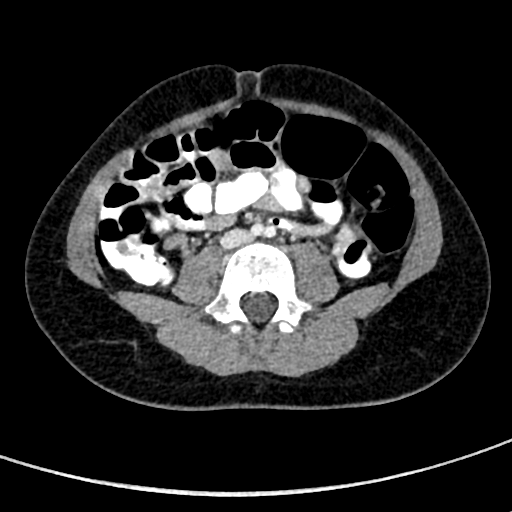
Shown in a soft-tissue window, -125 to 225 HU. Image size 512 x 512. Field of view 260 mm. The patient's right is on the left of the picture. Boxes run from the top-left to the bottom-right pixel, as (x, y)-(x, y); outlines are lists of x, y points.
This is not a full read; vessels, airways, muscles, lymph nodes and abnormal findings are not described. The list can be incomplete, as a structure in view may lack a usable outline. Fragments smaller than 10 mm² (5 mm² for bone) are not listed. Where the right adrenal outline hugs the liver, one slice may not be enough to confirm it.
Axial CT, female aged 5, contrast given.
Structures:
[{"structure": "small bowel", "location": ["outline (249, 99) (269, 100) (286, 111) (287, 116) (275, 138) (277, 154) (283, 165) (298, 176) (331, 183) (340, 190) (356, 230) (370, 246) (367, 275) (351, 279) (339, 270) (330, 251) (332, 233) (301, 237) (272, 225) (270, 214) (260, 209) (245, 209) (235, 224) (223, 231) (169, 230) (159, 234) (145, 206) (136, 200) (123, 203) (113, 214) (98, 216) (110, 184) (140, 146) (164, 132) (179, 132) (205, 125) (210, 129) (216, 146) (225, 152) (237, 137) (225, 113)"]},
{"structure": "large bowel", "location": ["outline (128, 204) (138, 204) (144, 209) (157, 237) (159, 250) (174, 266) (173, 277) (162, 286) (137, 283) (128, 274) (113, 267) (99, 247) (97, 226) (100, 220) (114, 217)", "(212, 118)-(234, 149)", "outline (300, 112) (353, 122) (384, 144) (397, 158) (410, 182) (416, 204) (411, 233) (399, 251) (384, 256) (374, 249) (357, 226) (363, 209) (348, 194) (341, 180) (309, 177) (285, 163) (279, 151) (280, 134) (292, 115)"]},
{"structure": "bone", "location": ["outline (253, 244) (276, 248) (289, 258) (295, 295) (306, 308) (287, 331) (283, 330) (274, 318) (278, 300) (270, 291) (247, 291) (240, 297) (239, 307) (244, 315) (243, 320) (224, 322) (206, 311) (206, 305) (212, 303) (221, 293) (224, 273) (231, 257)"]},
{"structure": "body surface (skin)", "location": ["outline (279, 63) (317, 66) (363, 86) (402, 117) (441, 162) (477, 222) (489, 260) (489, 304) (475, 342) (459, 364) (433, 385) (396, 401) (365, 407) (316, 411) (170, 411) (145, 407) (107, 393) (82, 377) (64, 360) (42, 333) (30, 309) (25, 288) (25, 259) (32, 231) (44, 206) (107, 125) (154, 84) (184, 70) (208, 64) (254, 69)"]}]